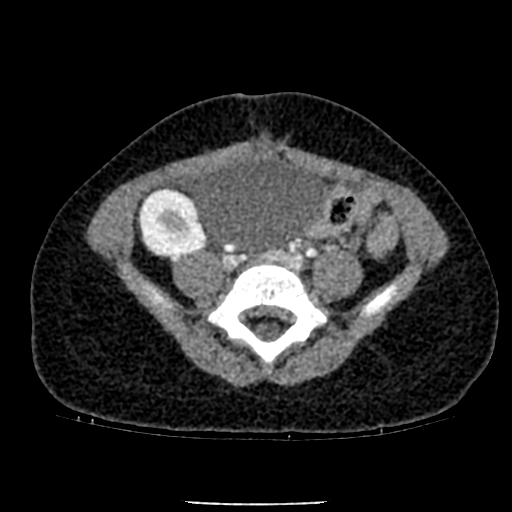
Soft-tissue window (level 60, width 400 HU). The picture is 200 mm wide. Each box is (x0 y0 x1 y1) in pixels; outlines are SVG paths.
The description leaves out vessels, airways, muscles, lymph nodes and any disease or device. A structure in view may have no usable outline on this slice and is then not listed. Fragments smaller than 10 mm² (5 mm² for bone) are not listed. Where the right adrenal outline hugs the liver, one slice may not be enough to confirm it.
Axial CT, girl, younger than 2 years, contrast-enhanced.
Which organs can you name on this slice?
Large intestine, right kidney and urinary bladder.
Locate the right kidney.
Outline M162 188L181 192L193 201L205 235L206 245L204 247L178 255H159L145 245L139 222L140 209L151 192Z; 5.5 cm².
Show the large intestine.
Outline M339 181L350 187L376 191L382 201L380 209L395 216L399 236L395 247L385 260L371 259L366 248L357 251L345 249L339 245L335 237H304L323 214L332 190Z; 6.9 cm².
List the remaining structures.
- Urinary bladder: outline M260 157L282 158L324 176L329 192L321 212L301 235L281 245L243 252L233 243L214 246L208 239L192 197L195 188L214 170Z; 14.9 cm²
- Bones: outline M260 266L284 269L295 276L308 301L324 316V320L316 325L306 338L290 343L270 360L264 359L244 340L231 337L210 319V315L223 302L238 279L248 270Z with a hole M257 303L285 307L295 314L296 321L277 340L262 341L238 319L242 310Z; (367 288 393 311)
- Skin surface: outline M271 92L311 94L358 112L416 157L453 196L479 240L497 292L495 340L481 373L455 405L437 415L406 425L357 433L169 431L105 421L66 407L41 381L31 350L32 272L44 236L57 212L102 165L169 114L216 96Z